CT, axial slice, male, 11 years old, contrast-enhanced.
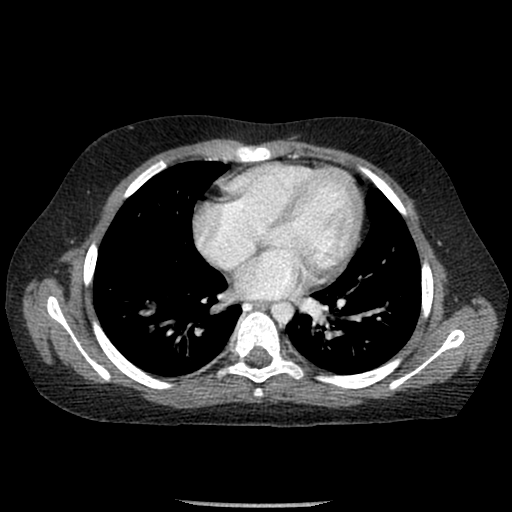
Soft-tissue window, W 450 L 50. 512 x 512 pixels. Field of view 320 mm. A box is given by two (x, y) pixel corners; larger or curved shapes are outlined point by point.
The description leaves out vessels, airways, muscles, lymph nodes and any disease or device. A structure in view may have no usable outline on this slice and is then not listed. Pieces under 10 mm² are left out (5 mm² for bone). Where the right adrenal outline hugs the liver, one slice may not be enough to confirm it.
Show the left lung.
Outline (375, 190) (397, 211) (415, 247) (419, 261) (419, 312) (411, 334) (390, 357) (369, 369) (339, 373) (317, 365) (304, 355) (292, 342) (286, 327) (300, 318) (309, 317) (309, 334) (320, 334) (320, 348) (330, 351) (329, 342) (347, 333) (336, 326) (339, 320) (359, 324) (365, 318) (372, 318) (391, 326) (381, 315) (392, 312) (387, 299) (382, 305) (341, 314) (348, 296) (374, 274) (372, 271) (364, 275) (360, 273) (354, 285) (335, 297) (331, 307) (316, 295) (342, 275) (366, 241) (372, 225) (366, 198).
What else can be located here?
Spinal canal: (249, 348)-(267, 363)
Right lung: outline (185, 162) (220, 162) (225, 168) (193, 204) (191, 239) (197, 253) (225, 281) (225, 287) (215, 294) (207, 313) (215, 316) (233, 306) (241, 311) (216, 355) (186, 373) (163, 375) (131, 361) (108, 336) (94, 306) (94, 278) (102, 241) (125, 202) (153, 177) with a hole (204, 295) (212, 298) (208, 304) (199, 302) with a hole (148, 297) (153, 297) (161, 309) (149, 318) (142, 318) (135, 311) with a hole (170, 317) (178, 320) (178, 328) (184, 327) (192, 318) (207, 330) (200, 338) (190, 334) (190, 357) (184, 360) (184, 339) (180, 342) (178, 355) (171, 347) (173, 339) (165, 338) (162, 328) (157, 328) (152, 334) (146, 330) (148, 323)
Heart: outline (296, 159) (335, 166) (356, 182) (362, 196) (357, 242) (345, 267) (320, 287) (285, 297) (245, 292) (229, 283) (198, 250) (193, 234) (198, 201) (212, 184) (238, 168) (266, 161)
Esophagus: (253, 301)-(269, 310)
Skeleton: outline (51, 296) (56, 299) (66, 323) (81, 348) (94, 362) (107, 371) (109, 374) (109, 377) (107, 379) (103, 378) (94, 369) (82, 354) (68, 331) (49, 314) (47, 310) (47, 301); outline (92, 246) (96, 249) (97, 255) (93, 272) (89, 281) (86, 283) (84, 281) (83, 273) (84, 261) (88, 250); outline (95, 326) (97, 326) (101, 330) (109, 342) (133, 366) (154, 380) (168, 384) (168, 387) (150, 387) (140, 383) (121, 371) (110, 360) (102, 349) (94, 331); outline (159, 162) (163, 162) (165, 164) (164, 167) (149, 177) (132, 193) (129, 195) (125, 195) (128, 187) (141, 174); outline (254, 312) (264, 314) (273, 323) (279, 345) (279, 356) (282, 360) (291, 362) (297, 366) (302, 372) (300, 377) (296, 378) (287, 372) (271, 375) (263, 381) (254, 381) (246, 375) (238, 373) (229, 372) (218, 376) (218, 372) (222, 369) (238, 363) (242, 363) (248, 368) (259, 370) (267, 367) (273, 361) (272, 356) (260, 345) (254, 344) (243, 356) (236, 351) (238, 342) (237, 327) (239, 322) (242, 318); outline (240, 148) (247, 148) (251, 151) (257, 148) (265, 148) (268, 150) (269, 156) (265, 159) (243, 161) (238, 152); outline (391, 362) (397, 362) (397, 364) (388, 374) (381, 379) (364, 387) (346, 388) (322, 380) (320, 378) (333, 378) (337, 376) (351, 376) (361, 374) (385, 366); outline (363, 168) (377, 176) (390, 188) (401, 202) (405, 209) (405, 212) (400, 211) (392, 203) (362, 170); outline (453, 330) (460, 330) (463, 332) (464, 338) (459, 345) (444, 350) (402, 383) (394, 388) (390, 387) (390, 384) (392, 382) (411, 373) (428, 360) (443, 345) (447, 337); outline (424, 266) (429, 268) (433, 281) (433, 295) (431, 305) (429, 312) (426, 315) (424, 313) (424, 308) (422, 304) (422, 269)
Outer skin contour: outline (173, 114) (202, 114) (265, 123) (328, 116) (367, 118) (408, 131) (431, 151) (449, 176) (469, 220) (509, 291) (489, 359) (457, 411) (437, 419) (307, 427) (145, 425) (80, 417) (58, 407) (40, 392) (22, 359) (6, 310) (6, 279) (12, 255) (74, 161) (90, 143) (124, 124)